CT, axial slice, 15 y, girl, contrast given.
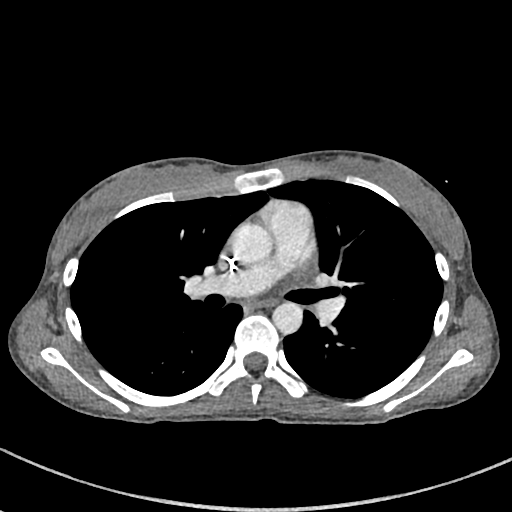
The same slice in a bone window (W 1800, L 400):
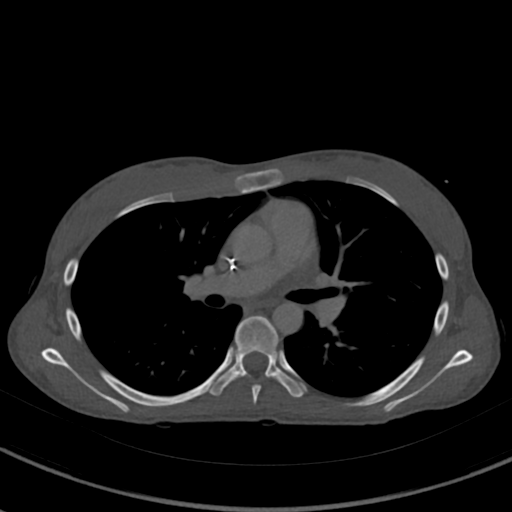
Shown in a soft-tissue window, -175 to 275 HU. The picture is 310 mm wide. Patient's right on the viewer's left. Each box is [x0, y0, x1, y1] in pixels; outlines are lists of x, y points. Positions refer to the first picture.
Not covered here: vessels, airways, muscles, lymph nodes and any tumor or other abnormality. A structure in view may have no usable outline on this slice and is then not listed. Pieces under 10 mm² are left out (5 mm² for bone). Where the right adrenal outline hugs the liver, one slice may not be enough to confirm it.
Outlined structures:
Spinal canal at outline 251,354 261,354 266,359 266,365 260,372 253,372 245,366 244,361 246,357. The right lung is at outline 253,192 263,192 264,201 229,232 215,261 198,273 178,276 183,281 183,293 190,300 204,303 208,296 217,294 225,301 223,308 229,304 241,308 241,318 223,360 198,385 174,395 147,393 113,375 86,344 70,298 80,259 92,241 115,220 151,204 243,196. Left lung: outline 307,180 333,180 360,186 398,208 431,247 443,286 429,338 417,356 388,383 358,397 339,397 316,389 297,373 284,352 284,339 302,326 304,314 308,312 321,328 336,336 338,330 333,322 347,299 342,289 347,287 350,290 365,283 338,277 344,250 350,241 339,247 337,262 330,275 320,268 320,246 312,211 298,199 279,196 280,186; [330, 286, 339, 297]. Heart at outline 274,199 296,202 308,210 315,250 296,272 266,291 249,294 222,274 220,257 235,230. Esophagus at [254, 297, 279, 309]. Right breast: outline 164,162 205,163 217,168 218,172 130,199 104,216 59,263 52,263 52,253 60,226 84,196 119,172. The left breast is at outline 339,155 386,160 410,170 425,180 446,201 461,224 465,236 462,259 458,261 452,257 413,209 391,187 370,177 331,170 323,165 326,160. Skeleton at outline 48,347 55,348 72,369 86,382 103,394 108,395 124,403 129,409 125,412 113,403 97,394 80,381 66,367 62,365 52,364 46,361 41,356 40,353 42,350; outline 74,258 77,260 77,269 75,272 75,276 71,283 66,285 63,282 63,273 67,263; outline 67,308 69,308 75,314 79,323 79,340 75,338 68,326 65,317 65,311; outline 257,315 266,318 275,328 278,337 275,350 283,352 285,360 298,376 284,369 278,360 275,361 275,365 305,386 306,391 301,396 294,397 275,378 265,375 268,357 259,351 251,351 243,357 242,363 247,374 232,380 218,395 206,391 184,402 166,406 136,403 118,393 100,374 102,370 130,388 152,396 172,397 183,394 202,384 215,372 224,361 230,347 236,349 235,334 239,324 244,319; outline 170,192 173,198 172,201 164,200 148,203 136,207 117,217 116,216 121,210 138,200; outline 274,168 276,168 281,173 282,177 281,182 276,185 243,193 240,192 236,186 235,180 238,176; [251, 384, 261, 403]; outline 347,178 359,178 361,180 364,180 380,187 386,191 398,204 396,205 369,187 353,183 350,181 346,181; outline 422,356 424,357 423,363 414,376 403,387 389,397 370,405 347,405 361,401 370,394 386,386; outline 459,349 465,349 468,351 473,356 472,359 464,364 448,368 415,395 400,402 389,411 384,410 383,408 387,403 414,392 428,382; outline 445,301 448,303 449,306 447,319 443,329 439,334 436,335 434,330 434,321 436,313 441,304; [436, 253, 449, 279]. Outer skin contour at outline 318,150 363,151 395,160 429,182 459,216 469,240 473,271 493,312 499,337 495,368 473,395 448,407 360,425 277,421 138,423 76,411 41,390 15,363 9,348 12,323 40,279 48,246 60,221 93,186 130,166 165,158 199,157 229,164 247,164.